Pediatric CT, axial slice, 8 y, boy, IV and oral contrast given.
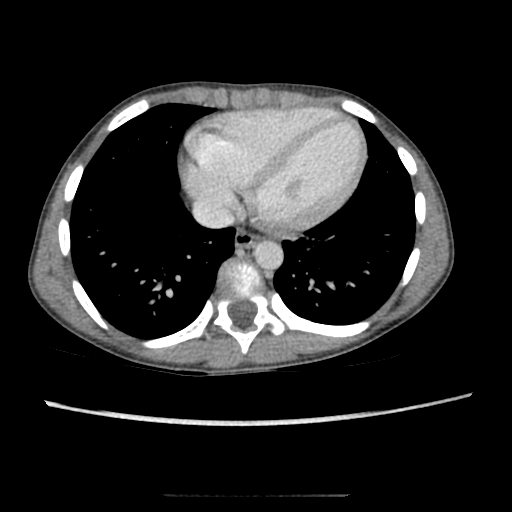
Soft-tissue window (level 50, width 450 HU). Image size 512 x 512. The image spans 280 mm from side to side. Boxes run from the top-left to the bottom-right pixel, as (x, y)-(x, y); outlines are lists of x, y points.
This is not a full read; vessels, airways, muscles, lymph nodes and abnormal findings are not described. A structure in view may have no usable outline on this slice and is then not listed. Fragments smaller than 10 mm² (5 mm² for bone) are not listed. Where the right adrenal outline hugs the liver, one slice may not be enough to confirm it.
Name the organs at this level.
Right lung, heart, spinal canal, esophagus and left lung.
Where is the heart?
Outline (298, 106) (336, 110) (352, 117) (360, 125) (367, 159) (349, 198) (332, 215) (301, 232) (253, 234) (230, 226) (212, 228) (200, 224) (185, 201) (178, 171) (178, 150) (187, 131) (196, 121) (211, 114).
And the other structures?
Right lung: outline (162, 104) (187, 104) (209, 109) (186, 127) (177, 144) (175, 168) (179, 188) (176, 193) (183, 207) (202, 227) (233, 230) (233, 252) (219, 264) (211, 292) (192, 321) (166, 335) (137, 337) (112, 324) (80, 282) (72, 260) (70, 219) (82, 175) (104, 141) (123, 124) with a hole (162, 266) (166, 273) (164, 286) (172, 288) (174, 296) (170, 299) (163, 294) (149, 306) (145, 302) (156, 296) (150, 291) (154, 285) (151, 279) (163, 277)
Spinal canal: (228, 300)-(258, 325)
Esophagus: (235, 232)-(254, 257)
Left lung: outline (363, 120) (380, 132) (409, 176) (415, 217) (413, 245) (393, 290) (371, 314) (352, 323) (321, 323) (295, 313) (284, 302) (274, 286) (274, 275) (284, 262) (283, 242) (315, 241) (316, 238) (311, 237) (308, 231) (341, 209) (357, 189) (369, 157) (368, 142) (360, 124) with a hole (310, 277) (315, 279) (322, 291) (320, 294) (307, 289) with a hole (326, 279) (334, 280) (335, 290) (326, 286)
Bones: (58, 219)-(69, 254); outline (78, 166) (81, 166) (82, 168) (81, 176) (72, 198) (67, 200) (64, 196) (65, 185) (71, 173); outline (74, 282) (77, 282) (81, 286) (100, 318) (106, 325) (105, 327) (102, 327) (97, 323) (79, 302) (73, 290); outline (142, 100) (145, 100) (148, 105) (145, 110) (131, 117) (113, 129) (108, 128) (111, 121) (120, 112); outline (208, 301) (211, 303) (212, 313) (202, 333) (199, 336) (181, 341) (171, 346) (161, 348) (153, 348) (147, 345) (147, 343) (152, 340) (169, 336) (187, 327) (199, 316); outline (255, 295) (262, 296) (266, 299) (267, 311) (278, 319) (283, 324) (284, 328) (281, 333) (275, 334) (273, 332) (273, 324) (270, 322) (266, 322) (250, 342) (247, 351) (244, 353) (241, 350) (241, 346) (238, 341) (214, 321) (218, 316) (219, 303) (227, 302) (226, 311) (228, 317) (231, 320) (231, 324) (229, 327) (230, 329) (232, 331) (238, 331) (242, 333) (255, 331) (258, 328) (254, 322) (254, 318) (257, 313) (257, 305) (251, 299); (242, 266)-(255, 295); outline (274, 294) (278, 295) (284, 305) (292, 313) (300, 318) (311, 322) (331, 326) (346, 326) (365, 322) (367, 326) (359, 333) (344, 337) (325, 336) (300, 329) (291, 329) (273, 310) (271, 306) (271, 299); outline (345, 100) (354, 102) (365, 108) (371, 113) (375, 120) (369, 121) (363, 117) (346, 110) (342, 106) (342, 103); (398, 147)-(416, 174); (403, 249)-(420, 284); (415, 193)-(426, 223)
Skin surface: outline (194, 81) (236, 84) (279, 82) (336, 88) (363, 99) (396, 126) (417, 147) (431, 168) (445, 199) (451, 224) (453, 262) (446, 280) (433, 298) (403, 323) (342, 355) (271, 371) (229, 375) (155, 370) (112, 355) (53, 319) (32, 293) (28, 266) (42, 208) (62, 166) (85, 135) (125, 99) (149, 88)